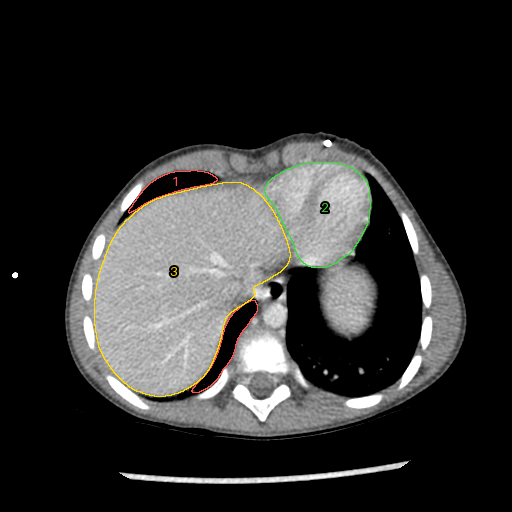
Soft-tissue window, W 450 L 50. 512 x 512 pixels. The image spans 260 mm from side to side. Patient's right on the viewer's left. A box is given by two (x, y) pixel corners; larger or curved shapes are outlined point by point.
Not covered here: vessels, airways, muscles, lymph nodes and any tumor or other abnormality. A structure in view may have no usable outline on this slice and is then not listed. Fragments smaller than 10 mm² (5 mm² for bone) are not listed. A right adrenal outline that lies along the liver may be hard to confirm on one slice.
Pediatric CT, axial slice, girl, 7 years old, IV and oral contrast given.
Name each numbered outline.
1: right lung
2: heart
3: liver
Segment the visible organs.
[{"structure": "spinal canal", "location": ["outline (258, 372) (263, 372) (271, 380) (271, 387) (265, 393) (257, 393) (253, 391) (250, 387) (250, 378)"]},
{"structure": "right lung", "location": ["outline (190, 170) (208, 172) (215, 176) (217, 180) (210, 184) (186, 188) (157, 197) (137, 209) (129, 213) (128, 212) (129, 208) (138, 195) (150, 182) (169, 172)", "outline (250, 300) (255, 300) (257, 304) (257, 311) (237, 339) (231, 359) (218, 378) (210, 386) (199, 392) (192, 392) (192, 388) (206, 373) (216, 356) (224, 327) (229, 317) (241, 305)"]},
{"structure": "left lung", "location": ["outline (372, 179) (393, 207) (409, 243) (421, 297) (419, 335) (401, 374) (381, 387) (366, 379) (370, 376) (361, 365) (355, 367) (357, 377) (350, 382) (339, 371) (325, 366) (319, 355) (315, 359) (306, 356) (312, 370) (320, 367) (310, 378) (292, 356) (286, 341) (290, 316) (288, 287) (294, 277) (305, 274) (311, 279) (321, 325) (333, 339) (355, 344) (373, 331) (378, 322) (382, 285) (369, 257) (359, 254) (372, 223)"]},
{"structure": "heart", "location": ["outline (310, 162) (337, 162) (350, 166) (369, 187) (369, 218) (362, 235) (349, 254) (326, 267) (311, 267) (300, 260) (276, 209) (264, 192) (267, 182) (275, 175)"]},
{"structure": "esophagus", "location": ["outline (270, 280) (279, 280) (283, 283) (285, 291) (281, 299) (273, 301) (261, 296) (261, 286)"]},
{"structure": "liver", "location": ["outline (222, 182) (241, 182) (264, 198) (287, 240) (289, 261) (280, 272) (256, 285) (254, 296) (226, 317) (217, 351) (202, 378) (171, 395) (154, 396) (136, 391) (113, 372) (96, 338) (95, 289) (108, 246) (124, 221) (148, 202) (168, 194)"]},
{"structure": "spleen", "location": ["outline (338, 266) (356, 266) (364, 270) (371, 277) (375, 286) (375, 302) (368, 322) (360, 333) (352, 336) (337, 332) (330, 325) (321, 305) (320, 283) (322, 276) (327, 270)"]},
{"structure": "bones", "location": ["(81, 274)-(92, 300)", "(83, 316)-(94, 348)", "(92, 235)-(105, 259)", "outline (109, 375) (115, 378) (135, 394) (148, 407) (146, 409) (140, 408) (123, 398) (110, 385) (107, 379) (107, 376)", "(121, 184)-(141, 210)", "outline (224, 370) (227, 371) (228, 375) (223, 386) (210, 397) (199, 397) (201, 394) (212, 387) (218, 381)", "outline (239, 384) (244, 386) (248, 390) (250, 395) (256, 400) (264, 400) (268, 398) (274, 392) (275, 389) (281, 385) (285, 385) (288, 388) (289, 395) (285, 399) (277, 403) (269, 411) (265, 419) (262, 421) (251, 409) (234, 396) (233, 391)", "outline (266, 334) (276, 339) (281, 345) (287, 370) (285, 372) (270, 372) (266, 370) (245, 371) (241, 357) (241, 350) (244, 344) (248, 344) (249, 341) (254, 338) (256, 339)", "(346, 395)-(381, 408)", "(399, 355)-(421, 388)", "(402, 213)-(418, 252)", "(421, 276)-(431, 306)", "(421, 317)-(432, 348)"]},
{"structure": "skin surface", "location": ["outline (313, 132) (345, 138) (369, 151) (392, 177) (443, 254) (457, 281) (465, 307) (463, 340) (449, 367) (420, 393) (369, 421) (327, 433) (287, 439) (241, 439) (199, 429) (171, 427) (135, 417) (107, 400) (78, 369) (68, 345) (65, 323) (66, 295) (72, 270) (88, 234) (102, 213) (140, 171) (175, 150) (201, 144) (251, 148) (286, 136)"]}]